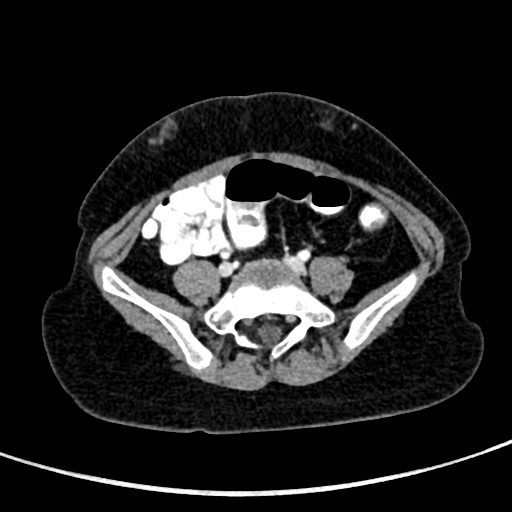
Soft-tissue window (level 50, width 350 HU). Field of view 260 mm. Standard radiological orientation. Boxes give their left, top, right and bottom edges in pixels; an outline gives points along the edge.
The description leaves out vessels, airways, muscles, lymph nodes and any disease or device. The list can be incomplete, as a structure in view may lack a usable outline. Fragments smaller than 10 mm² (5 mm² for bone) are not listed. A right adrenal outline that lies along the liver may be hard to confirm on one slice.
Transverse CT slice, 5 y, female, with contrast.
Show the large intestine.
Outline (164, 196) (169, 196) (171, 198) (171, 208) (169, 212) (157, 224) (154, 236) (151, 238) (145, 238) (142, 234) (142, 228) (152, 211) (161, 198); outline (251, 157) (276, 160) (343, 180) (351, 191) (350, 201) (336, 213) (321, 214) (305, 200) (296, 203) (275, 197) (264, 208) (268, 230) (265, 242) (253, 249) (238, 250) (232, 245) (228, 234) (225, 185) (230, 168); left=358, top=200, right=389, bottom=232.
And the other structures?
- Small intestine: outline (219, 175) (224, 177) (221, 226) (233, 251) (220, 251) (210, 255) (191, 253) (179, 263) (173, 265) (165, 263) (160, 257) (161, 222) (172, 210) (171, 194)
- Bones: outline (106, 267) (141, 298) (186, 322) (193, 336) (211, 354) (209, 363) (199, 369) (192, 366) (187, 361) (176, 339) (160, 320) (140, 305) (105, 290) (103, 287) (102, 272); outline (251, 285) (266, 291) (282, 286) (293, 286) (326, 307) (333, 314) (333, 320) (321, 326) (311, 325) (302, 338) (280, 355) (273, 357) (272, 348) (281, 343) (301, 323) (301, 318) (295, 314) (279, 312) (264, 312) (250, 318) (243, 317) (234, 323) (233, 328) (238, 336) (245, 337) (256, 346) (241, 345) (230, 332) (219, 333) (213, 329) (204, 316) (226, 294) (232, 295) (239, 288); outline (412, 274) (415, 277) (415, 283) (409, 293) (391, 306) (381, 316) (367, 336) (359, 344) (352, 348) (348, 346) (345, 339) (350, 331) (353, 320) (362, 311) (390, 292)
- Skin surface: outline (261, 92) (312, 96) (361, 117) (402, 150) (452, 203) (467, 228) (470, 240) (461, 287) (465, 307) (483, 337) (483, 352) (475, 373) (457, 393) (427, 409) (314, 429) (226, 435) (171, 433) (118, 425) (87, 414) (71, 400) (56, 379) (44, 348) (41, 326) (46, 301) (66, 279) (72, 267) (78, 240) (78, 214) (86, 194) (117, 153) (158, 119) (203, 99)